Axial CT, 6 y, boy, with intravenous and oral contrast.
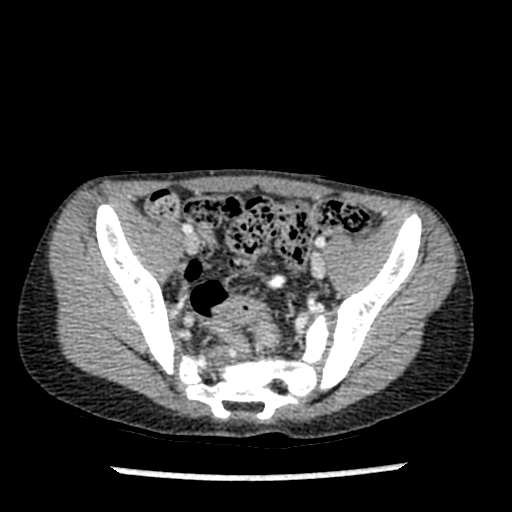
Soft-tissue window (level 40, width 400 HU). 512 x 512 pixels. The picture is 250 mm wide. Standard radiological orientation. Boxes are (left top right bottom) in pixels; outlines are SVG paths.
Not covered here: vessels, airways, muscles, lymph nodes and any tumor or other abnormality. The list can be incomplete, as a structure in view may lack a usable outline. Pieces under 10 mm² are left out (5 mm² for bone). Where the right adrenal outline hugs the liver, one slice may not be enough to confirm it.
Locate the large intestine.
Outline M162 187L185 194L256 193L307 200L338 197L366 208L371 216V225L361 233L333 229L318 233L311 243L303 275L291 293L279 340L249 357L219 358L209 354L198 332L183 277L186 261L201 246L196 229L185 222H158L144 209L146 196Z.
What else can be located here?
- Bones: outline M102 205H109L113 209L132 253L160 287L173 344L172 373H168L150 351L139 324L128 313L131 307L126 297L101 254L96 234V218Z; outline M320 315L324 318L328 334L320 358L308 364L316 377L312 389L302 396L293 394L288 384L279 377L272 378L262 386L279 396L289 395L296 403L281 405L268 418L262 419L257 415L264 410L263 401L223 399L221 404L229 412L223 418L216 416L210 405L187 396L186 388L189 385L182 381L179 373L183 357L198 363V383L207 387L225 382V369L231 366L249 362L255 364L262 360H280L286 363L299 361L306 364L302 358L306 351L307 332Z; outline M413 215L418 217L421 229L412 268L382 304L346 374L332 386L321 388L323 368L334 341L338 309L346 299L376 278L390 256L405 219Z
- Skin surface: outline M223 168L317 175L408 194L434 207L457 237L473 292V348L467 367L456 384L433 401L380 423L312 439L280 435L220 438L161 434L97 417L64 403L42 388L20 353L17 310L30 260L58 204L76 186L101 174Z